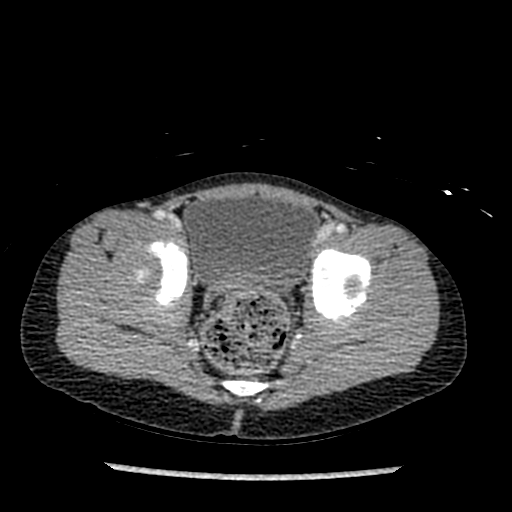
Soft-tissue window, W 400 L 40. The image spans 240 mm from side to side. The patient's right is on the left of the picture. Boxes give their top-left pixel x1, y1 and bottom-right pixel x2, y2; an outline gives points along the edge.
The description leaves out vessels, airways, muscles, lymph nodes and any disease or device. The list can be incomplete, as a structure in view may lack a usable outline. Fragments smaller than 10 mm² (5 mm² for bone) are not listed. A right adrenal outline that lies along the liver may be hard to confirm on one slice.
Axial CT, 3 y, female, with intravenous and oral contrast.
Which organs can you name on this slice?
Bladder and rectum.
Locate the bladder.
Outline [247, 194, 289, 202, 316, 216, 317, 231, 300, 278, 265, 284, 238, 273, 207, 281, 197, 276, 184, 220, 186, 207, 201, 198].
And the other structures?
Rectum: outline [250, 287, 269, 288, 285, 297, 295, 319, 293, 333, 281, 360, 270, 371, 249, 376, 222, 373, 206, 360, 197, 331, 222, 297]
Bone: outline [155, 242, 161, 242, 165, 246, 171, 243, 177, 246, 177, 249, 186, 257, 186, 283, 184, 290, 181, 295, 176, 296, 166, 304, 162, 304, 156, 299, 161, 293, 161, 284, 164, 270, 160, 255, 152, 248, 152, 245]; outline [241, 380, 266, 384, 266, 386, 263, 389, 256, 391, 252, 394, 240, 395, 233, 392, 223, 384, 225, 381]; outline [326, 249, 358, 255, 366, 260, 370, 267, 367, 281, 364, 278, 364, 273, 359, 270, 349, 270, 341, 276, 339, 292, 349, 306, 355, 310, 349, 315, 335, 315, 327, 318, 320, 310, 316, 309, 314, 304, 312, 289, 314, 261]
Body surface (skin): outline [230, 172, 275, 174, 304, 182, 350, 204, 390, 218, 417, 236, 449, 272, 463, 306, 466, 352, 455, 378, 436, 393, 366, 423, 320, 435, 277, 440, 190, 435, 143, 425, 74, 399, 39, 380, 24, 357, 20, 328, 34, 276, 52, 244, 74, 224, 98, 210]